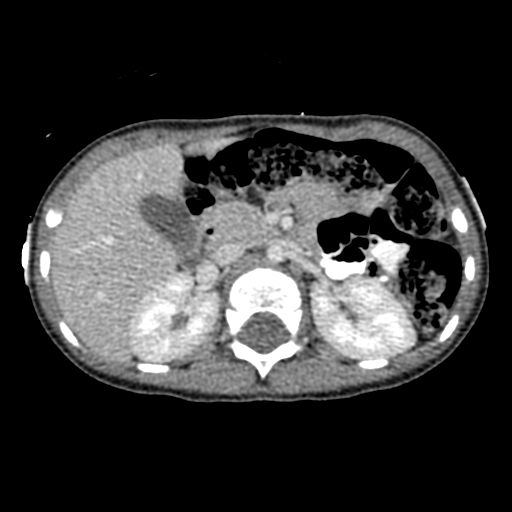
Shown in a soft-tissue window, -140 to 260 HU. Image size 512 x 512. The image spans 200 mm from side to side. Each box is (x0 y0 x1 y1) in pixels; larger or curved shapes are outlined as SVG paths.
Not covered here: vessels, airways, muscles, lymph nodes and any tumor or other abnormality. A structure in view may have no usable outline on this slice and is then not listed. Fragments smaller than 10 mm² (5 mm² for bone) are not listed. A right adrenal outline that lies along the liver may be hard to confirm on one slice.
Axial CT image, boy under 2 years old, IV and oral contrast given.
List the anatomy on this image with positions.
| Structure | Location |
|---|---|
| Vertebral canal | outline M259 311H266L276 315L283 322L287 330V337L283 343L273 351L266 354H261L254 351L243 341L240 335V330L248 317L251 314Z |
| Liver | outline M224 136L238 137L208 152L182 155L176 196L151 190L139 197L137 207L141 219L172 246L176 264L133 307L127 327L130 363L124 365L103 359L74 333L54 295L52 243L72 196L96 168L115 157L159 145L185 146Z; area 28.1 cm² |
| Gallbladder | outline M153 191L162 192L177 198L186 211L198 222L197 250L192 257L178 261L172 243L153 229L142 217L139 202L145 193Z; area 3.8 cm² |
| Pancreas | outline M227 201H242L256 208L264 220L276 231L275 234L258 245L239 243L226 238L214 225L210 217L212 211L218 205Z; area 3.1 cm² |
| Duodenum | outline M207 209L210 210V223L226 240V242L222 243L209 254L200 256L198 254V249L201 231V220Z; area 1.1 cm² |
| Small bowel | outline M303 181L321 184L343 200L372 192L387 195L390 221L413 236L387 282L376 274L365 272L352 273L340 280L327 277L295 233L293 208L262 199L264 194L278 192Z; area 13.2 cm² |
| Large bowel | outline M270 125L333 140H387L411 152L428 169L437 184L450 229L446 240L459 251L463 272L451 309L432 337L425 341L420 339L404 305L389 287L416 236L394 223L385 192L371 191L343 198L334 189L313 180L295 181L270 192L247 185L236 198L222 200L206 208L199 220L190 213L179 195L184 156L210 154L257 128Z; area 31.5 cm² |
| Right kidney | outline M178 270L189 272L194 285L184 304L173 316V324L177 328L182 327L202 296L210 290H215L219 298L215 324L205 341L179 360L167 363L138 360L133 356L129 343L130 324L136 306L170 273Z; area 8.4 cm² |
| Left kidney | outline M353 275L376 277L395 296L415 332L416 339L412 346L385 358L355 359L342 354L322 338L310 306L311 284L313 281L319 283L341 311L355 321L357 317L342 294L345 279Z; area 9.6 cm² |
| Bone | (40 251 50 278); (46 210 61 227); (60 322 78 345); (138 363 168 372); outline M256 268H269L294 281L299 292L300 304L298 308L301 310L298 328L294 335L276 314L267 310L254 312L238 331L234 334L230 332L226 311L235 309L230 302L232 286L239 277Z; outline M234 341H237L247 346L259 354H268L282 344L287 343L289 341H293L296 345L300 347L290 356L281 358L275 362L265 375L262 376L258 369L251 362L236 356L231 346Z; (359 359 387 368); (440 315 458 341); (452 208 467 232); (464 256 474 280) |
| Body surface (skin) | outline M345 114L384 116L420 131L465 179L481 210L488 254L485 296L465 337L438 365L401 385L340 399L197 402L135 393L103 383L82 371L55 345L38 319L30 299L22 253L28 226L42 195L60 169L82 148L112 130L153 119Z |